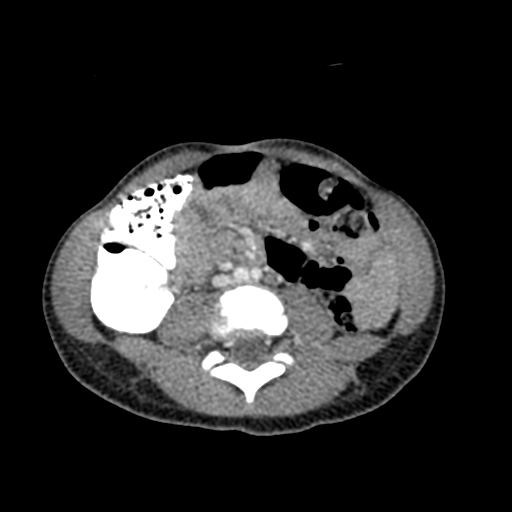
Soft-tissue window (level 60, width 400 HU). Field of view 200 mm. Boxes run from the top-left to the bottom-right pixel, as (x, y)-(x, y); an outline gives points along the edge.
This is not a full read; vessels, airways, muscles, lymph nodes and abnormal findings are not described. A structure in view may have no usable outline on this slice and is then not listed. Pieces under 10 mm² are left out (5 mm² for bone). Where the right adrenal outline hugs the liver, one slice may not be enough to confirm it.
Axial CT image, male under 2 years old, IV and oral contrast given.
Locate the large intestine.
Outline (238, 150) (266, 153) (261, 166) (247, 183) (204, 191) (200, 183) (194, 181) (182, 206) (173, 213) (169, 232) (174, 237) (175, 265) (165, 268) (165, 283) (154, 286) (146, 281) (142, 288) (169, 289) (174, 295) (159, 324) (153, 330) (141, 333) (119, 331) (104, 324) (92, 309) (90, 288) (98, 269) (100, 238) (111, 225) (110, 210) (121, 199) (144, 186) (187, 170) (214, 154); outline (287, 159) (312, 163) (344, 176) (360, 187) (373, 205) (380, 221) (380, 231) (393, 253) (397, 278) (396, 307) (381, 330) (362, 329) (356, 335) (346, 336) (324, 309) (322, 292) (340, 294) (352, 289) (358, 284) (359, 269) (346, 250) (342, 235) (328, 230) (328, 216) (307, 215) (279, 193) (278, 170) (280, 163).
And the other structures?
- Small intestine: outline (270, 158) (277, 161) (275, 193) (304, 217) (324, 221) (324, 231) (338, 237) (356, 270) (352, 285) (337, 291) (323, 288) (314, 293) (287, 291) (264, 281) (259, 265) (236, 265) (233, 259) (229, 259) (217, 266) (209, 286) (177, 290) (174, 275) (178, 267) (175, 215) (186, 207) (194, 193) (194, 184) (203, 193) (248, 186)
- Bones: (202, 351)-(224, 370); outline (278, 353) (287, 354) (292, 359) (291, 363) (278, 360) (276, 362) (285, 367) (284, 371) (278, 376) (273, 377) (262, 384) (256, 390) (253, 399) (250, 402) (246, 400) (245, 393) (237, 385) (216, 377) (210, 373) (213, 368) (227, 363) (234, 363) (244, 370) (252, 371) (262, 364) (274, 361) (274, 356); outline (240, 288) (261, 288) (269, 291) (279, 300) (283, 308) (282, 313) (287, 319) (285, 328) (279, 334) (269, 335) (257, 328) (235, 328) (224, 335) (214, 330) (215, 324) (221, 326) (226, 323) (226, 318) (220, 313) (220, 297)
- Skin surface: outline (266, 137) (298, 140) (336, 154) (403, 198) (424, 221) (441, 259) (445, 293) (439, 331) (421, 369) (392, 398) (367, 413) (282, 435) (254, 435) (155, 421) (126, 411) (87, 389) (60, 359) (43, 311) (45, 272) (64, 232) (127, 172) (158, 150) (196, 140) (243, 143)